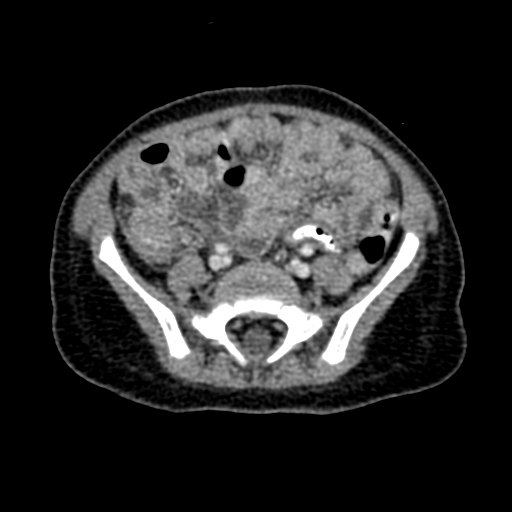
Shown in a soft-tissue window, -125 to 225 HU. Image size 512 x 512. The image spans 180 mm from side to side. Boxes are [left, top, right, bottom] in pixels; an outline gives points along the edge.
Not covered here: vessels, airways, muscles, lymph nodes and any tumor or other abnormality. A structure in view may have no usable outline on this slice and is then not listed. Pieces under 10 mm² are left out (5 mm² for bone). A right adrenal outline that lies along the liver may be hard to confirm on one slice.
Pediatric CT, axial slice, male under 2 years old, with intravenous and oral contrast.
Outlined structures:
- Small intestine: outline 247,114 269,114 285,123 302,117 333,128 348,144 360,142 368,145 375,159 383,159 393,183 399,217 389,247 371,273 361,278 351,276 346,267 346,244 321,219 301,217 288,222 261,257 249,257 225,241 207,237 183,221 169,221 159,209 136,203 130,195 116,188 122,164 139,146 159,138 180,136 202,126 218,125 222,128 232,118
- Large intestine: [121, 205, 171, 263]; outline 304,218 323,222 342,242 345,247 345,252 342,254 325,252 311,240 303,241 288,247 280,238 280,235 288,224
- Bones: outline 107,237 111,238 121,262 134,281 146,293 164,305 172,313 179,332 189,350 189,352 182,357 178,358 170,353 163,328 149,305 137,291 99,257 102,242; outline 262,297 281,302 284,306 295,306 308,315 317,316 321,320 321,325 309,337 295,343 281,356 270,362 268,358 283,344 286,338 288,325 276,314 265,311 252,309 237,313 225,323 224,330 228,340 242,356 244,360 242,362 224,344 216,339 206,337 192,322 195,316 206,318 221,304 226,303 233,306 239,300; outline 408,233 412,233 418,240 417,248 410,262 365,307 353,327 343,358 337,363 329,363 322,355 328,347 341,316 360,302 379,284 398,255
- Skin surface: outline 284,83 323,87 358,103 398,135 439,183 453,218 464,264 462,303 466,348 459,366 445,380 427,389 322,415 165,411 124,399 83,378 62,357 54,340 50,314 52,235 60,203 70,184 114,135 158,106 206,90